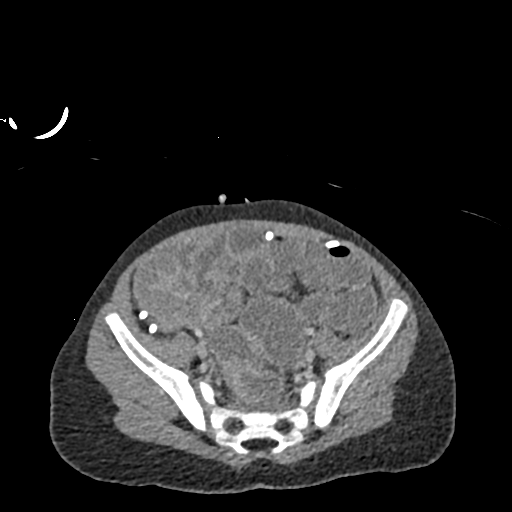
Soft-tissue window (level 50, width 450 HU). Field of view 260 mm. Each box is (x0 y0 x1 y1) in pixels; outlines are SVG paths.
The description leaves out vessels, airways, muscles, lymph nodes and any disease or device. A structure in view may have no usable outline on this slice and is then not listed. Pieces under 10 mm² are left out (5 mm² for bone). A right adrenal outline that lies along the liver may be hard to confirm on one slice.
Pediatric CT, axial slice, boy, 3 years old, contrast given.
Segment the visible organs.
The small intestine is at outline M236 228H265L315 239L337 240L368 262L373 281L347 290L324 292L297 280L289 293H264L253 299L243 308L236 322H225L203 330L152 333L138 315L132 294L134 274L139 265L167 246Z. Large intestine at outline M363 284H371L379 299L377 316L366 331L356 337H346L324 325L313 324L306 332L299 357L291 366L267 365L255 383L248 404H242L234 396L214 361L206 339L207 331L239 322L246 307L266 295L295 303L309 293H342Z. The rectum is at (250 368 288 408). Bones at outline M112 313L118 315L134 338L149 353L187 376V381L202 409L205 423L203 430L194 426L171 396L128 357L105 319Z; (200 382 214 404); outline M298 408L302 409L307 416V424L298 430L301 434V439L286 446L279 452L273 451L279 442L268 435L243 439L239 444L246 450L245 453H239L231 446L221 445L216 440L217 430L212 426L210 417L214 409L237 410L245 414H282Z with a hole M228 416L242 419L248 427L236 436H230L221 428L223 420Z with a hole M285 416L293 421L296 427L287 434H280L271 426Z; (301 382 315 406); outline M394 299L401 300L407 307L397 329L385 347L358 372L346 388L329 422L322 427L318 426L314 418L316 405L326 380V372L353 357L373 338L384 322Z. The skin surface is at outline M263 199L303 204L341 222L377 247L416 288L443 334L453 363L455 422L444 451L432 462L404 471L354 475L294 489H257L223 494L107 482L72 467L59 454L50 434V381L62 346L102 278L138 235L172 212L222 200Z.